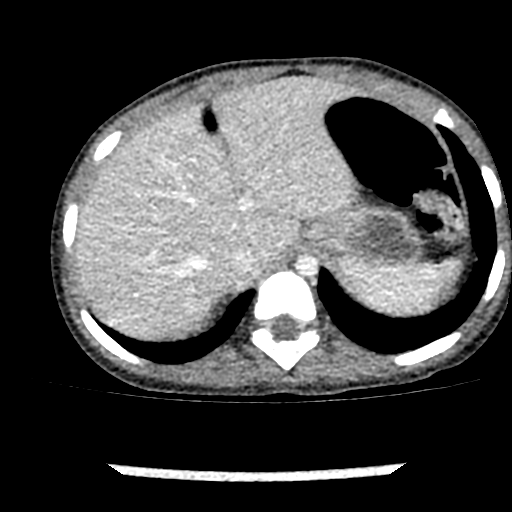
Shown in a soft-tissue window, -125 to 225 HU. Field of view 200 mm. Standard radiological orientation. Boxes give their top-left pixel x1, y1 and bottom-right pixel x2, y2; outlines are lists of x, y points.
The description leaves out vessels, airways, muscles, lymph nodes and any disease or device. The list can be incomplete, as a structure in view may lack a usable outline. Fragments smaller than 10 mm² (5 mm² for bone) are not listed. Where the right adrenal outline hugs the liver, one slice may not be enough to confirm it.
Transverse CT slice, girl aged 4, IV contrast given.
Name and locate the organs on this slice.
| Structure | Location |
|---|---|
| Spinal canal | x1=274 y1=314 x2=296 y2=336 |
| Right lung | outline [246, 293, 250, 293, 249, 302, 231, 332, 212, 349, 186, 361, 170, 363, 168, 361, 155, 361, 148, 357, 143, 357, 118, 342, 109, 331, 124, 338, 147, 344, 177, 344, 179, 342, 187, 342, 199, 338, 215, 328, 226, 315, 232, 303, 239, 296] |
| Left lung | outline [442, 130, 449, 131, 461, 143, 479, 171, 493, 213, 495, 252, 479, 298, 456, 327, 415, 347, 379, 351, 356, 341, 338, 326, 318, 292, 320, 275, 325, 271, 339, 292, 354, 306, 390, 320, 427, 318, 458, 298, 480, 258, 474, 244, 464, 184] |
| Esophagus | x1=302 y1=219 x2=331 y2=240 |
| Liver | outline [290, 76, 325, 80, 362, 92, 332, 101, 322, 113, 324, 131, 351, 175, 355, 190, 353, 205, 334, 216, 302, 220, 295, 241, 255, 281, 226, 294, 191, 331, 180, 337, 135, 337, 103, 321, 89, 306, 80, 286, 77, 236, 88, 196, 108, 162, 140, 132, 197, 104, 200, 105, 200, 129, 205, 135, 215, 137, 221, 132, 213, 103, 216, 97] |
| Spleen | outline [449, 257, 461, 260, 462, 270, 459, 277, 436, 305, 410, 315, 383, 313, 365, 305, 349, 290, 339, 269, 340, 260, 369, 270, 387, 272, 426, 263, 438, 264] |
| Stomach | outline [367, 207, 391, 210, 406, 217, 415, 226, 422, 242, 422, 252, 417, 260, 394, 269, 373, 269, 353, 261, 336, 247, 333, 241, 333, 221, 346, 212] |
| Large intestine | x1=200 y1=103 x2=219 y2=136; outline [360, 96, 394, 104, 419, 118, 433, 131, 447, 156, 462, 199, 466, 227, 459, 243, 449, 245, 435, 240, 410, 213, 378, 198, 356, 178, 331, 140, 323, 117, 329, 105] |
| Skeleton | x1=63 y1=204 x2=77 y2=247; outline [82, 310, 84, 310, 108, 336, 128, 353, 134, 356, 138, 360, 138, 362, 134, 363, 122, 359, 104, 347, 86, 327, 81, 315]; x1=94 y1=132 x2=120 y2=160; outline [259, 329, 266, 329, 271, 334, 271, 338, 276, 343, 281, 341, 294, 341, 302, 333, 308, 331, 315, 331, 319, 338, 312, 348, 302, 355, 290, 368, 285, 369, 253, 342, 253, 333]; x1=255 y1=271 x2=315 y2=321; outline [454, 333, 459, 333, 459, 337, 452, 345, 442, 352, 413, 364, 401, 365, 395, 361, 395, 359, 400, 355, 417, 350, 436, 340]; x1=434 y1=109 x2=453 y2=127; x1=482 y1=166 x2=500 y2=207; x1=485 y1=250 x2=504 y2=299 |
| Outer skin contour | outline [314, 56, 356, 57, 385, 64, 432, 86, 464, 113, 481, 142, 499, 195, 510, 208, 507, 213, 511, 272, 506, 301, 510, 301, 510, 305, 485, 341, 465, 360, 406, 385, 322, 396, 218, 397, 154, 392, 112, 376, 83, 350, 68, 328, 58, 305, 51, 274, 50, 238, 54, 210, 63, 181, 80, 149, 93, 132, 118, 110, 156, 86, 187, 72, 235, 60] |